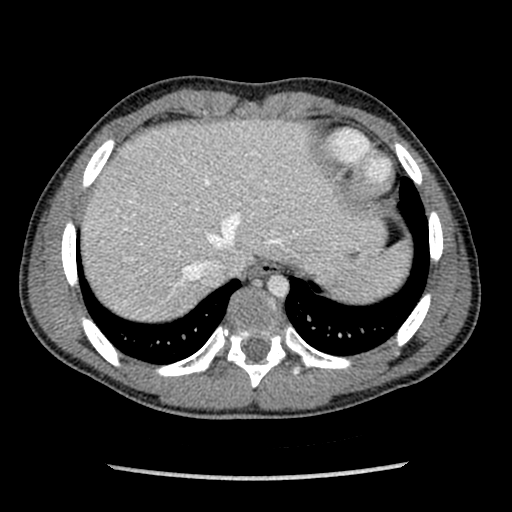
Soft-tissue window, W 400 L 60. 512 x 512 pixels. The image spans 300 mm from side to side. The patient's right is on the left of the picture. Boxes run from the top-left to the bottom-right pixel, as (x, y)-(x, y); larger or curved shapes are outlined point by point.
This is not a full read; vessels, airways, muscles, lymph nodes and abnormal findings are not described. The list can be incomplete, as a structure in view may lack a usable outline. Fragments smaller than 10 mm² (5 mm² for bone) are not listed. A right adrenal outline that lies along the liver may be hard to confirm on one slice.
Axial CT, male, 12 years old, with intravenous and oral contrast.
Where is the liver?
Outline (247, 120) (283, 120) (316, 125) (311, 159) (348, 210) (373, 211) (381, 216) (385, 233) (382, 251) (375, 257) (361, 257) (358, 251) (310, 251) (302, 256) (303, 266) (300, 269) (255, 254) (243, 270) (231, 277) (227, 276) (226, 265) (221, 260) (209, 258) (197, 266) (196, 280) (212, 289) (181, 316) (147, 322) (109, 309) (96, 296) (88, 281) (82, 260) (81, 226) (110, 161) (129, 140) (149, 132) (175, 126); about 135.6 cm² on this slice.
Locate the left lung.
Outline (405, 178) (415, 188) (427, 222) (429, 254) (421, 293) (396, 329) (379, 343) (344, 353) (333, 353) (311, 345) (298, 332) (286, 311) (292, 278) (303, 281) (316, 296) (351, 308) (379, 306) (396, 296) (406, 285) (414, 266) (415, 243) (399, 205) (400, 185) with a hole (346, 330) (352, 337) (349, 339) (345, 335) (339, 339) (337, 332); about 24.8 cm² on this slice.
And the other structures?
- Spinal canal: (243, 335)-(269, 359)
- Right lung: outline (234, 280) (238, 282) (238, 286) (229, 292) (223, 315) (209, 336) (192, 353) (172, 361) (146, 359) (123, 351) (92, 316) (82, 291) (83, 281) (96, 302) (108, 313) (124, 322) (153, 329) (172, 324) (187, 316) (211, 294); about 15.7 cm² on this slice
- Heart: outline (335, 124) (351, 124) (360, 128) (390, 154) (397, 169) (397, 176) (393, 190) (387, 197) (374, 203) (360, 203) (354, 200) (321, 158) (316, 149) (316, 139) (324, 128); about 15.3 cm² on this slice
- Esophagus: (256, 261)-(281, 275); about 1.1 cm² on this slice
- Spleen: outline (407, 238) (412, 241) (409, 273) (395, 291) (376, 301) (361, 304) (338, 301) (305, 270) (306, 254) (346, 254) (373, 259) (398, 241); about 15.5 cm² on this slice
- Skeleton: (61, 223)-(76, 284); outline (108, 140) (111, 140) (113, 142) (111, 151) (99, 173) (90, 184) (85, 186) (83, 184) (83, 175) (85, 169) (94, 153); outline (83, 319) (89, 320) (110, 343) (116, 352) (118, 365) (109, 362) (95, 348) (85, 332) (83, 326); outline (220, 327) (223, 331) (227, 330) (227, 335) (223, 337) (223, 345) (215, 353) (205, 369) (177, 376) (165, 376) (158, 372) (160, 368) (188, 358) (197, 352); outline (232, 336) (239, 336) (241, 338) (240, 349) (245, 356) (244, 362) (247, 365) (266, 364) (268, 362) (266, 357) (271, 348) (271, 339) (276, 336) (279, 336) (281, 348) (285, 354) (275, 365) (266, 372) (257, 385) (252, 386) (249, 374) (241, 366) (233, 360) (229, 360) (227, 357) (231, 348) (230, 339); outline (289, 327) (291, 327) (301, 339) (311, 348) (315, 350) (321, 350) (323, 352) (327, 351) (337, 358) (341, 358) (348, 361) (349, 364) (344, 368) (321, 368) (318, 366) (306, 365) (303, 360) (303, 357) (294, 351) (286, 343) (284, 338) (284, 331) (286, 328); outline (396, 144) (399, 144) (403, 147) (417, 164) (421, 173) (421, 181) (419, 183) (417, 183) (409, 175) (402, 165) (396, 152); outline (426, 295) (429, 295) (429, 306) (424, 318) (409, 339) (401, 345) (399, 345) (397, 336) (400, 328) (419, 302); (429, 212)-(442, 259)
- Outer skin contour: outline (188, 75) (242, 82) (296, 77) (334, 80) (371, 94) (412, 131) (436, 162) (461, 204) (479, 266) (481, 298) (477, 321) (463, 346) (443, 366) (416, 383) (330, 413) (288, 419) (199, 419) (157, 411) (128, 399) (68, 366) (39, 341) (22, 311) (18, 277) (28, 224) (42, 191) (80, 139) (116, 103) (153, 82)